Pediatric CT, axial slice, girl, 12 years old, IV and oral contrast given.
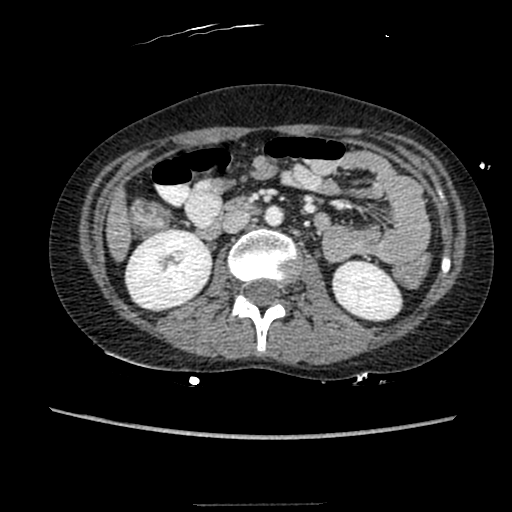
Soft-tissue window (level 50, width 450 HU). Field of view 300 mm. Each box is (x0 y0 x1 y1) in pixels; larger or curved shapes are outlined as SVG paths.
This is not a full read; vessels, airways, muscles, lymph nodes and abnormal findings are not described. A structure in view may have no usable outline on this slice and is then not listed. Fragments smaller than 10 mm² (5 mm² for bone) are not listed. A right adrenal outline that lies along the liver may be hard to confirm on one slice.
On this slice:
Liver at (106 188 130 262). Right kidney at outline M170 229L187 231L197 236L210 252L211 269L205 284L191 299L167 309L152 311L138 306L132 299L125 281L126 264L131 253L142 242Z. The large intestine is at (131 197 171 236); (392 254 431 288). Small intestine: outline M206 146H223L232 152L229 175L236 183L222 194V204L213 221L209 225L199 227L188 218L182 204L172 206L156 192L150 179V169L157 162L184 150Z; outline M282 135L324 138L353 150H369L386 158L399 176H410L418 181L423 188L421 198L430 225L425 250L400 263H390L371 254L352 255L338 263L328 261L322 252V236L313 224L316 213H325L337 226L365 230L386 224L391 216L390 207L384 195L378 198L329 195L284 185L279 182V173L267 180L249 178L242 182L240 178L250 169L252 160L262 153L263 143Z. Duodenum: outline M238 197L247 198L258 208L259 211L255 214L239 210L232 212L224 220L219 233L212 238H203L196 233L197 230L210 227L218 217L223 206L228 201Z. The left kidney is at outline M356 260L376 266L391 279L401 301L395 314L381 320H370L350 312L337 300L332 285L334 274L343 264Z. The bones are at outline M255 230L277 232L289 238L293 243L295 249L294 256L282 260L277 265L281 273L278 279L262 277L244 281L235 276L230 270L228 258L233 246L244 235Z; outline M240 296L254 305L262 316L269 308L276 305L282 306L284 310V314L282 316L275 318L270 323L265 335V347L263 350H260L258 348V336L256 326L253 320L249 317H241L233 313L236 299Z; (442 259 449 270). The skin surface is at outline M240 84L307 86L382 106L426 128L467 169L489 217L493 237V273L479 314L448 349L406 371L383 374L364 370L340 381H315L262 368L217 372L161 371L139 367L109 355L72 320L52 281L48 240L56 205L74 171L99 144L125 126L191 96Z.